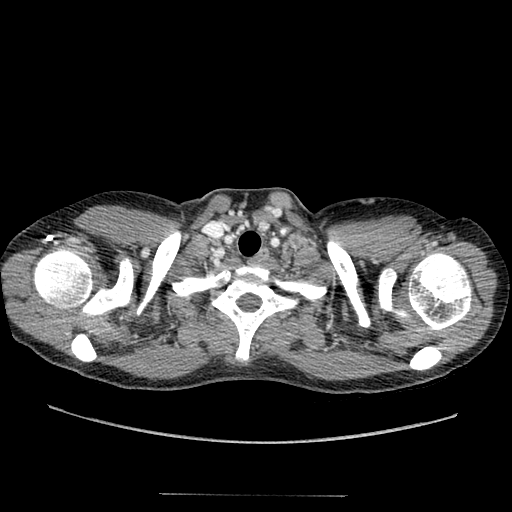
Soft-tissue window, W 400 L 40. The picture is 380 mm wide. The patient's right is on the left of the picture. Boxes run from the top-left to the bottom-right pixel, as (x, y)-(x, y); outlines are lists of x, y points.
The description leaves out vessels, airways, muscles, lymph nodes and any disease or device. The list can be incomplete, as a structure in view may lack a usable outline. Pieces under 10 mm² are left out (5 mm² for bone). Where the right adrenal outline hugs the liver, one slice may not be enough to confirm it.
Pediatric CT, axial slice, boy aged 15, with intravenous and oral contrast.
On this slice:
- Spinal canal: (237, 292)-(261, 313)
- Esophagus: outline (264, 248) (267, 249) (266, 257) (258, 263) (249, 265) (247, 262) (248, 259); 1.1 cm²
- Bones: outline (60, 250) (71, 252) (79, 257) (87, 265) (89, 269) (87, 276) (91, 281) (91, 288) (87, 297) (83, 299) (80, 296) (69, 307) (59, 307) (45, 300) (39, 293) (34, 280) (38, 263) (47, 255); (71, 334)-(95, 361); outline (124, 260) (129, 261) (133, 271) (133, 284) (129, 300) (123, 305) (113, 307) (102, 313) (86, 313) (83, 310) (84, 306) (99, 291) (109, 290) (116, 284) (120, 272) (120, 264); outline (175, 232) (179, 234) (179, 246) (175, 257) (152, 296) (146, 302) (142, 309) (138, 312) (138, 308) (143, 302) (150, 284) (152, 277) (152, 263) (156, 251) (160, 244) (168, 236); outline (223, 271) (227, 271) (229, 273) (229, 278) (226, 280) (220, 278) (217, 281) (216, 285) (213, 287) (209, 287) (199, 291) (194, 291) (187, 295) (179, 295) (173, 288) (173, 285) (175, 283) (181, 282) (186, 278) (205, 278) (210, 275) (217, 275); outline (236, 280) (252, 282) (259, 286) (264, 285) (275, 294) (295, 302) (292, 307) (276, 311) (261, 322) (251, 338) (246, 359) (236, 355) (240, 341) (236, 325) (229, 316) (213, 305) (214, 300) with a hole (248, 291) (257, 294) (262, 300) (261, 306) (254, 312) (243, 312) (235, 303) (240, 295); outline (242, 267) (262, 268) (268, 272) (267, 278) (264, 280) (250, 272) (240, 274) (237, 270); outline (278, 281) (306, 283) (322, 287) (324, 288) (325, 292) (320, 297) (310, 299) (297, 291) (292, 291) (283, 288) (277, 283); outline (330, 242) (336, 243) (344, 250) (353, 264) (357, 278) (356, 290) (369, 319) (369, 324) (367, 326) (363, 326) (360, 324) (358, 314) (330, 259) (328, 254) (328, 244); (378, 269)-(395, 309); (399, 312)-(403, 315); outline (433, 254) (444, 254) (452, 258) (464, 272) (464, 279) (470, 291) (469, 308) (465, 314) (440, 329) (432, 328) (413, 308) (406, 284) (409, 270); (410, 347)-(440, 369)
- Skin surface: outline (224, 188) (282, 188) (312, 210) (355, 198) (397, 198) (420, 204) (448, 218) (471, 220) (488, 235) (510, 274) (509, 297) (497, 332) (474, 359) (443, 377) (398, 391) (347, 394) (314, 391) (265, 379) (232, 379) (165, 391) (123, 389) (59, 369) (15, 337) (1, 293) (0, 256) (25, 228) (48, 214) (103, 192) (142, 192) (178, 202)